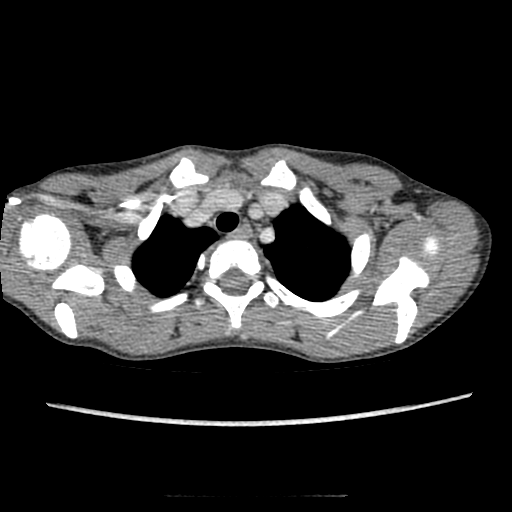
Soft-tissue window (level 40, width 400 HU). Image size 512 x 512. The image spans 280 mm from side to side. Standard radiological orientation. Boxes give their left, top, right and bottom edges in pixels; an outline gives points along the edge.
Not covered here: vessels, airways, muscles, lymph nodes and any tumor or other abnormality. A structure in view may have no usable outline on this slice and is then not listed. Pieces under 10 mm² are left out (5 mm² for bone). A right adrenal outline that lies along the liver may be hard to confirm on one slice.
Pediatric CT, axial slice, 8-year-old boy, IV and oral contrast given.
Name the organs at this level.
Right lung, spinal canal, esophagus and left lung.
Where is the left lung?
Outline (292, 206) (301, 206) (339, 235) (349, 250) (347, 274) (335, 292) (321, 301) (311, 301) (291, 291) (276, 276) (272, 263) (264, 253) (264, 248) (276, 238) (274, 221); 16.6 cm².
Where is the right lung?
Outline (163, 216) (178, 220) (189, 230) (209, 228) (217, 236) (199, 253) (189, 278) (182, 286) (174, 293) (164, 296) (157, 295) (140, 282) (132, 266) (134, 255) (150, 237); 12.1 cm².
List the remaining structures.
- Spinal canal: left=219, top=269, right=248, bottom=297
- Esophagus: left=225, top=228, right=247, bottom=239
- Bones: left=20, top=214, right=70, bottom=269; left=52, top=265, right=104, bottom=295; left=54, top=303, right=77, bottom=337; left=115, top=266, right=134, bottom=291; outline (157, 203) (161, 203) (162, 206) (159, 217) (150, 233) (144, 239) (142, 239) (138, 235) (139, 225) (151, 213) (152, 208); left=154, top=294, right=185, bottom=310; outline (182, 158) (187, 158) (190, 160) (194, 170) (199, 174) (207, 176) (207, 181) (199, 184) (197, 183) (188, 186) (177, 187) (173, 183) (170, 176) (173, 170) (180, 163); left=198, top=254, right=204, bottom=268; outline (212, 280) (213, 283) (220, 289) (223, 294) (227, 296) (238, 297) (244, 296) (248, 292) (250, 287) (257, 281) (260, 281) (263, 284) (263, 288) (260, 293) (252, 298) (245, 306) (240, 316) (240, 325) (238, 327) (233, 327) (231, 325) (230, 315) (228, 311) (215, 298) (205, 292) (203, 287) (206, 282) (210, 282); left=209, top=240, right=260, bottom=278; outline (280, 160) (283, 160) (285, 162) (285, 165) (292, 173) (295, 179) (295, 184) (289, 189) (280, 186) (268, 185) (262, 181) (269, 175) (272, 168); left=264, top=292, right=277, bottom=306; outline (269, 277) (278, 282) (296, 296) (310, 303) (326, 302) (354, 290) (357, 292) (357, 294) (354, 300) (341, 313) (322, 318) (314, 315) (307, 309) (306, 306) (293, 306) (290, 304) (286, 304) (270, 286) (267, 281); outline (305, 188) (307, 188) (311, 192) (315, 200) (328, 213) (330, 217) (329, 223) (326, 223) (315, 216) (301, 202) (300, 193); left=352, top=235, right=369, bottom=273; outline (402, 257) (415, 263) (426, 274) (428, 282) (424, 287) (415, 287) (408, 294) (415, 303) (417, 311) (406, 337) (403, 341) (398, 343) (395, 340) (398, 331) (398, 304) (391, 301) (376, 305) (373, 302) (379, 287) (397, 269) (399, 259)
- Skin surface: outline (264, 144) (290, 144) (369, 155) (467, 203) (482, 216) (491, 238) (488, 262) (474, 291) (450, 317) (409, 347) (380, 357) (340, 363) (316, 363) (284, 353) (245, 347) (200, 350) (148, 361) (120, 359) (57, 340) (1, 295) (1, 211) (18, 188) (63, 168) (126, 160) (178, 146) (238, 149)